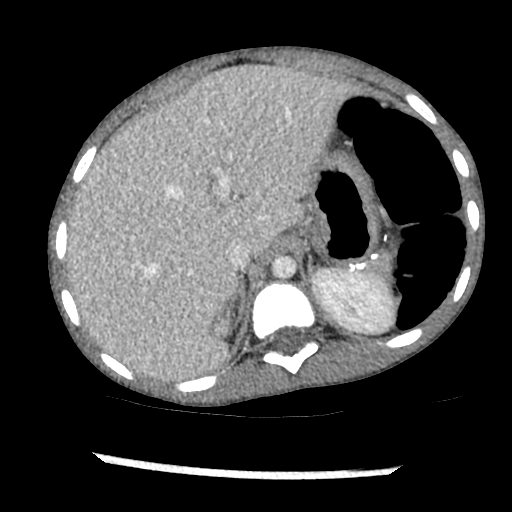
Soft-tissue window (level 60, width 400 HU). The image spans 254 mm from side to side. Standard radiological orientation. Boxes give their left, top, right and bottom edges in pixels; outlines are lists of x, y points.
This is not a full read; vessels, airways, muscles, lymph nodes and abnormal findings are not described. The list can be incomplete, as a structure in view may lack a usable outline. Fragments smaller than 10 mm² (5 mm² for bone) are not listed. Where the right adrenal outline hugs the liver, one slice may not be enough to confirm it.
Axial CT image, male aged 9, with intravenous contrast.
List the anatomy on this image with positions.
Spinal canal: left=273, top=326, right=303, bottom=353
Liver: outline (243, 63) (310, 72) (356, 84) (365, 91) (346, 95) (338, 105) (327, 148) (311, 176) (299, 221) (237, 271) (235, 288) (211, 320) (211, 334) (218, 341) (229, 344) (223, 364) (213, 372) (189, 379) (153, 379) (108, 353) (93, 340) (86, 328) (72, 294) (68, 272) (66, 236) (70, 210) (94, 156) (125, 120) (178, 94) (214, 70)
Stomach: outline (336, 150) (346, 153) (363, 174) (380, 228) (379, 240) (367, 257) (343, 264) (332, 263) (316, 251) (311, 205) (315, 174) (324, 158)
Pancreas: left=365, top=247, right=393, bottom=279
Large intestine: outline (366, 92) (401, 104) (433, 128) (455, 166) (465, 207) (468, 255) (457, 283) (435, 315) (404, 332) (394, 328) (396, 299) (391, 279) (394, 247) (370, 182) (347, 139) (336, 127) (336, 116) (344, 99) (351, 94)
Right adrenal gland: left=230, top=273, right=245, bottom=328
Left adrenal gland: left=308, top=254, right=312, bottom=282
Right kidney: left=212, top=308, right=232, bottom=339
Left kidney: outline (318, 268) (354, 269) (384, 280) (394, 299) (394, 319) (390, 327) (381, 333) (359, 334) (334, 320) (319, 304) (313, 292) (312, 275)
Bones: left=55, top=222, right=66, bottom=258; left=61, top=290, right=78, bottom=324; left=73, top=147, right=95, bottom=182; left=101, top=354, right=132, bottom=379; left=177, top=376, right=215, bottom=392; left=253, top=283, right=313, bottom=337; outline (310, 343) (314, 343) (317, 346) (317, 349) (303, 360) (298, 369) (294, 373) (282, 365) (271, 364) (265, 361) (263, 358) (267, 353) (270, 352) (291, 357); left=387, top=329, right=421, bottom=347; left=406, top=95, right=435, bottom=123; left=453, top=150, right=468, bottom=176; left=454, top=267, right=470, bottom=300; left=467, top=201, right=479, bottom=229
Skin surface: outline (283, 45) (338, 52) (395, 76) (423, 96) (459, 136) (474, 162) (483, 200) (483, 247) (473, 289) (460, 312) (437, 338) (409, 358) (369, 377) (224, 407) (177, 405) (131, 391) (108, 378) (86, 358) (72, 339) (54, 300) (48, 273) (48, 230) (64, 180) (83, 143) (100, 121) (126, 97) (154, 78) (202, 56)